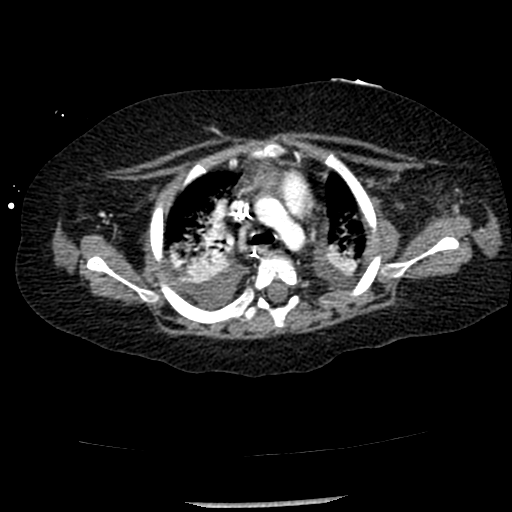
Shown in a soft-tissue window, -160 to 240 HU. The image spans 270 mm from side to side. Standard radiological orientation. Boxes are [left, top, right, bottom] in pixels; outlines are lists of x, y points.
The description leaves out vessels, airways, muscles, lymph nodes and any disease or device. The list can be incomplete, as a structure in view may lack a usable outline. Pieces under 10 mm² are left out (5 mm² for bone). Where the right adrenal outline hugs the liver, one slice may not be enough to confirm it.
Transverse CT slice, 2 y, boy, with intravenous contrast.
Outlined structures:
[{"structure": "spinal canal", "location": ["[267, 281, 287, 303]"]},
{"structure": "right lung", "location": ["outline 218,164 226,164 238,175 232,197 221,201 216,206 209,228 199,239 167,246 164,243 165,220 175,196 195,178"], "area": "about 9.7 cm² on this slice"},
{"structure": "left lung", "location": ["[324, 173, 358, 242]"], "area": "about 4.6 cm² on this slice"},
{"structure": "esophagus", "location": ["[246, 247, 266, 262]"]},
{"structure": "skeleton", "location": ["outline 95,256 99,257 115,274 132,285 143,290 151,290 155,292 156,296 154,301 152,303 142,301 140,294 132,287 104,271 90,269 87,266 88,260", "[150, 208, 162, 259]", "outline 163,286 169,288 190,305 209,312 220,310 235,301 247,289 250,289 252,291 252,298 240,315 229,317 227,319 212,323 205,323 195,321 182,315 166,298 162,291", "[185, 166, 203, 182]", "[246, 308, 254, 318]", "[256, 258, 295, 288]", "[258, 145, 284, 158]", "[258, 298, 268, 308]", "[270, 296, 297, 326]", "outline 331,156 336,159 354,177 365,192 371,203 375,215 374,228 370,225 367,220 356,196 346,180 335,168 327,163 327,159", "outline 376,257 379,257 379,266 372,281 364,291 357,295 354,295 353,292 356,286 365,273 368,266", "outline 445,237 454,238 457,241 458,246 452,249 438,250 420,257 410,264 400,275 389,276 384,271 383,268 386,265 408,262 419,257"]},
{"structure": "outer skin contour", "location": ["outline 327,79 364,81 410,98 467,132 486,149 510,212 510,297 499,309 456,331 351,351 310,371 244,376 184,371 151,359 105,349 52,326 30,307 16,278 20,204 39,170 66,145 117,110 153,96 186,90 262,88"]}]